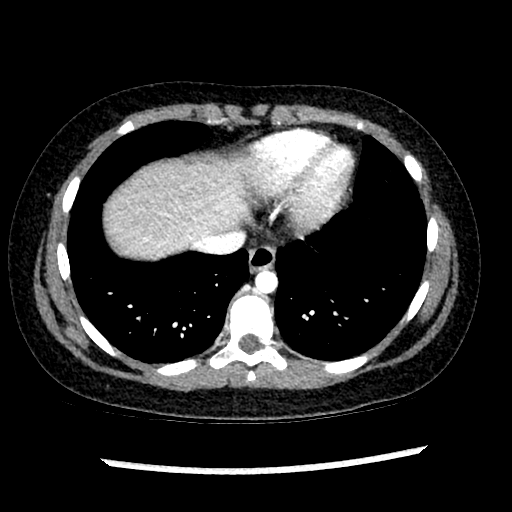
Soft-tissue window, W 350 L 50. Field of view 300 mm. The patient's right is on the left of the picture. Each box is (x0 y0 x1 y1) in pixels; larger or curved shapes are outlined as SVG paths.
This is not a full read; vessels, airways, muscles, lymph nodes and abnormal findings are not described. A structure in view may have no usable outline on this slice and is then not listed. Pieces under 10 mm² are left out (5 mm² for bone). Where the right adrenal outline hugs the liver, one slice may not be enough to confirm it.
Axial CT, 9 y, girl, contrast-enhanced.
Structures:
Right lung at outline M161 122H196L203 125L207 133L201 141L184 151L143 162L109 190L99 204V229L105 247L114 258L132 264H161L189 252L227 256L243 250L247 254V278L229 298L219 331L202 351L186 350L177 356L168 353L165 357L162 354L160 360L143 361L115 345L82 308L70 268L68 229L76 197L94 163L123 136Z with a hole M190 321L194 326L184 333L182 340L179 328Z; about 67.6 cm² on this slice. Liver: outline M234 150L243 151L251 174L243 221L239 227L213 233L198 239L185 250L156 259L124 257L111 247L104 232V205L112 192L133 173L165 158Z; about 41.0 cm² on this slice. Spinal canal at (239 334 259 353). The heart is at outline M291 127H311L345 140L355 152L356 172L348 194L321 225L298 237L273 239L251 231L246 224L245 208L253 180L246 149L259 136Z; about 34.6 cm² on this slice. Esophagus: (249 247 274 271); about 1.8 cm² on this slice. Left lung at outline M367 136L397 159L421 201L425 215V256L421 276L399 318L377 342L364 351L340 359L312 357L295 349L284 338L276 321V297L280 285L276 256L280 250L300 241L317 254L321 253L309 240L330 228L354 203V189Z with a hole M360 206L372 209L380 216L382 227L379 232L366 230L357 222L351 208Z with a hole M332 307L350 318L344 320L333 316Z with a hole M310 309L316 312L307 322L300 316Z; about 68.4 cm² on this slice. The skeleton is at (57 244 69 279); outline M74 178H77L79 180V183L71 206L67 211H65L62 207L63 196L70 182Z; outline M82 317L87 320L107 341L113 350V355L101 348L88 335L81 323L80 319Z; (119 121 133 133); (158 360 195 375); outline M246 295H255L261 298L269 308L272 322L270 340L273 342L269 346L285 361L286 365L281 370L267 361L249 365L241 360H233L217 369L210 365L212 357H224L225 353L219 352L228 344L231 337L229 329L230 310L236 300Z with a hole M248 332L257 335L266 347L252 354L242 351L237 342L242 335Z; (247 371 255 380); outline M363 356L366 358L365 361L360 366L347 372L333 373L329 372L325 368L326 364L329 363L340 362Z; (404 156 421 180); outline M424 282H427L428 284V290L424 300L414 315L408 319V311L410 305Z; (427 218 438 250). The outer skin contour is at outline M171 81L246 86L321 84L354 88L396 105L436 141L459 176L471 204L481 267L477 300L467 331L451 360L431 382L404 397L342 415L252 423L168 417L107 406L70 391L41 366L18 326L8 277L10 227L24 183L47 144L83 109L128 88Z.